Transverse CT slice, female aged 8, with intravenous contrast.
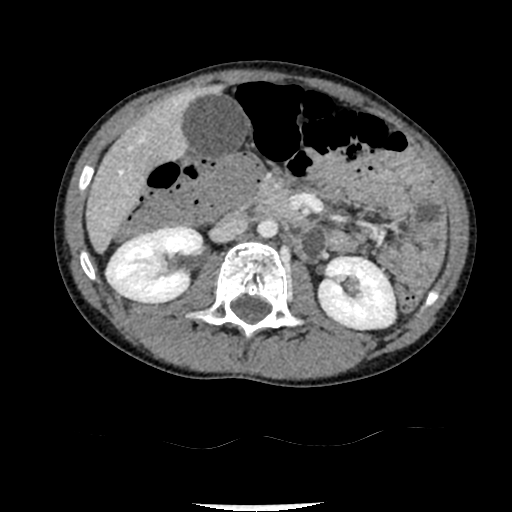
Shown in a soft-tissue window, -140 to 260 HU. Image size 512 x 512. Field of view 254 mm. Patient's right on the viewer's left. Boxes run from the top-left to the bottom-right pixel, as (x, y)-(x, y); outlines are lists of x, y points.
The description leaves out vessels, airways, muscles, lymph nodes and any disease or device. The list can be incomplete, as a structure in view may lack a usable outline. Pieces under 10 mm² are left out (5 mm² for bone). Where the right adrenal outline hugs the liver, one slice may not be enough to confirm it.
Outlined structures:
| Structure | Location |
|---|---|
| Spinal canal | outline (243, 294) (253, 294) (261, 296) (268, 302) (269, 311) (259, 321) (255, 323) (249, 323) (241, 319) (235, 313) (233, 309) (234, 302) (238, 296) |
| Liver | outline (218, 83) (224, 85) (220, 91) (203, 90) (183, 103) (177, 128) (185, 149) (176, 158) (159, 161) (148, 170) (137, 199) (98, 255) (87, 235) (85, 207) (94, 176) (107, 150) (128, 128) (164, 100) (193, 88) |
| Gallbladder | outline (204, 93) (221, 93) (228, 96) (241, 107) (247, 118) (248, 125) (244, 139) (232, 153) (223, 157) (207, 158) (195, 153) (187, 145) (180, 131) (179, 122) (184, 106) (195, 96) |
| Pancreas | outline (268, 175) (278, 176) (283, 179) (288, 188) (289, 207) (293, 211) (299, 211) (305, 217) (306, 221) (303, 225) (297, 226) (278, 219) (265, 209) (259, 198) (259, 189) (263, 180) |
| Duodenum | outline (254, 195) (263, 209) (270, 216) (281, 222) (297, 228) (302, 228) (311, 223) (322, 225) (327, 232) (328, 238) (327, 249) (322, 258) (317, 263) (313, 264) (307, 263) (301, 259) (284, 230) (274, 220) (270, 218) (258, 221) (248, 220) (241, 213) (239, 208) |
| Small intestine | outline (343, 105) (375, 114) (400, 128) (439, 184) (447, 214) (446, 250) (443, 264) (427, 289) (410, 287) (374, 259) (380, 247) (403, 232) (401, 221) (373, 215) (359, 217) (316, 193) (301, 191) (292, 194) (290, 191) (283, 165) (302, 145) (300, 120) (325, 118) |
| Large intestine | outline (249, 80) (300, 83) (329, 95) (335, 107) (323, 117) (300, 117) (297, 121) (301, 132) (298, 150) (285, 161) (269, 161) (256, 190) (208, 227) (199, 229) (189, 224) (173, 224) (138, 233) (115, 246) (112, 238) (140, 197) (146, 176) (155, 165) (176, 160) (186, 150) (204, 159) (218, 160) (254, 149) (248, 116) (231, 95) (235, 84); outline (394, 282) (399, 282) (411, 289) (419, 289) (425, 291) (417, 307) (410, 313) (405, 313) (400, 309) (397, 294) (394, 287) |
| Right kidney | outline (173, 226) (193, 228) (202, 237) (201, 247) (195, 255) (174, 255) (166, 265) (170, 272) (181, 270) (189, 274) (187, 288) (176, 297) (160, 303) (135, 301) (113, 289) (105, 276) (106, 264) (112, 254) (135, 236) |
| Left kidney | outline (342, 255) (365, 258) (383, 272) (395, 295) (394, 323) (382, 329) (353, 329) (338, 323) (324, 312) (317, 298) (317, 289) (324, 277) (327, 263) |
| Skeleton | (80, 167)-(92, 187); (80, 254)-(93, 277); outline (247, 242) (256, 242) (272, 248) (286, 267) (289, 291) (286, 306) (297, 321) (295, 324) (260, 327) (248, 334) (238, 324) (227, 321) (215, 324) (200, 317) (199, 315) (207, 312) (216, 301) (218, 277) (227, 254) (235, 246) with a hole (245, 291) (261, 295) (272, 306) (271, 311) (253, 325) (242, 321) (229, 306) (236, 296); (427, 293)-(436, 303) |
| Outer skin contour | outline (254, 60) (287, 62) (325, 70) (371, 90) (427, 132) (448, 154) (467, 186) (475, 213) (475, 253) (463, 296) (447, 323) (425, 346) (385, 371) (354, 381) (314, 387) (175, 375) (148, 365) (108, 342) (85, 320) (66, 289) (56, 258) (55, 207) (66, 166) (87, 131) (111, 107) (138, 90) (207, 66) |